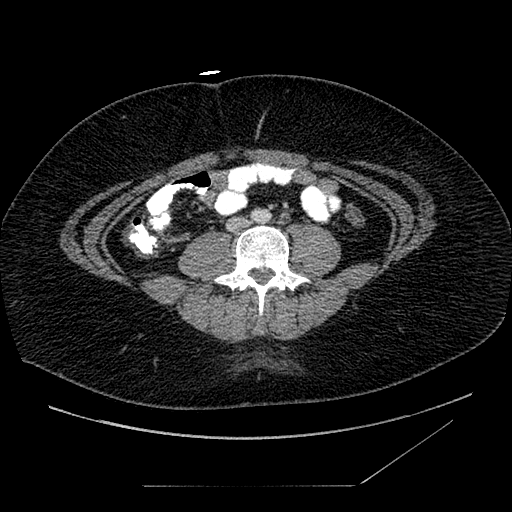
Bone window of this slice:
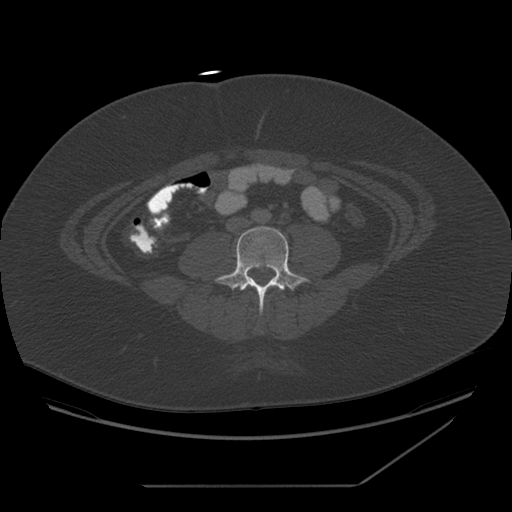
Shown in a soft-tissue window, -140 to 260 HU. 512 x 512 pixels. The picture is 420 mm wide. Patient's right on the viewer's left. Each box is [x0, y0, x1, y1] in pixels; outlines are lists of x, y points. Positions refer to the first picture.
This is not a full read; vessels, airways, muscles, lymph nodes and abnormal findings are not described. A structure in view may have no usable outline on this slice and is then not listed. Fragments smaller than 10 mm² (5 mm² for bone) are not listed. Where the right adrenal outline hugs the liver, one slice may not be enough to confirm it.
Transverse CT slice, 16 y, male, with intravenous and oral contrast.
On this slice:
- Large intestine: [125, 209, 167, 260]; [344, 204, 365, 226]; 11.5 cm²
- Small intestine: outline 238,163 294,166 332,179 337,182 336,194 341,206 331,214 329,221 314,221 302,208 302,186 269,181 250,186 246,191 248,203 240,211 225,215 191,189 184,188 175,196 169,227 160,232 154,228 146,211 146,202 166,183 190,172; 42.5 cm²
- Bones: outline 257,226 274,228 285,237 288,267 292,273 305,278 305,281 293,288 270,287 265,293 262,309 259,307 258,294 254,287 248,285 243,289 232,288 217,281 220,276 229,274 235,269 236,244 241,234 with a hole 262,266 270,268 273,272 271,279 265,285 258,284 247,273 254,267
- Skin surface: outline 256,74 320,78 370,94 426,126 474,168 498,200 510,223 510,289 496,330 462,357 416,379 378,393 312,405 192,412 149,409 91,393 29,365 14,338 2,295 0,239 2,219 37,164 71,128 116,100 159,86 215,82